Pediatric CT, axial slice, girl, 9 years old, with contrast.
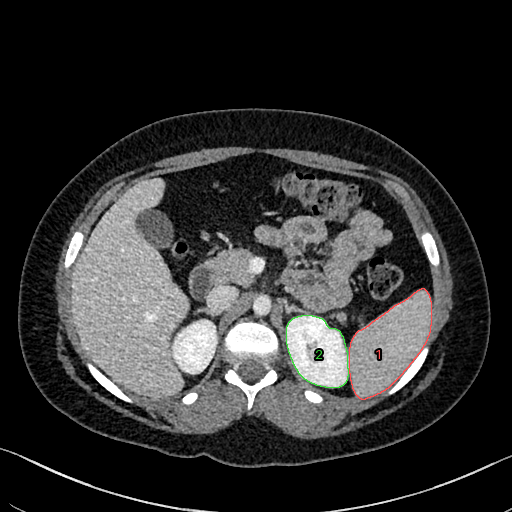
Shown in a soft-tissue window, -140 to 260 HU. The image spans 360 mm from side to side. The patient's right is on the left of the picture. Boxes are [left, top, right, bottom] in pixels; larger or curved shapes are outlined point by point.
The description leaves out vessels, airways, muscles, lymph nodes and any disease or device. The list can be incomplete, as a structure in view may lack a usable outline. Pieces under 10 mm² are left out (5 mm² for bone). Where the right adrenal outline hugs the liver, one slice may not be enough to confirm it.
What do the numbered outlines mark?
1: spleen
2: left kidney
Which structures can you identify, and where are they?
| Structure | Location |
|---|---|
| Liver | outline 155,177 161,177 165,182 163,197 158,205 140,209 132,224 160,255 172,282 185,294 189,307 169,341 171,358 182,380 181,390 173,395 150,398 116,381 89,354 76,333 70,288 78,259 104,215 130,188 |
| Gallbladder | [134, 210, 173, 248] |
| Right kidney | [171, 319, 217, 375] |
| Large intestine | [172, 240, 188, 259]; outline 292,170 311,173 318,178 353,182 361,187 363,198 348,219 343,221 321,219 294,197 274,186 273,181 275,178; [367, 256, 404, 300] |
| Duodenum | [188, 261, 213, 299] |
| Right adrenal gland | [193, 308, 214, 317] |
| Pancreas | [209, 248, 256, 287]; [329, 312, 347, 325]; [351, 316, 364, 327] |
| Spinal canal | [239, 360, 264, 381] |
| Small intestine | outline 297,216 310,216 323,222 327,229 325,239 322,241 305,242 301,253 287,258 282,249 266,245 260,242 254,235 254,229 262,224 278,229 285,220; outline 359,208 378,216 383,226 392,233 392,239 383,247 377,246 370,256 356,264 348,277 352,299 347,305 326,312 314,311 296,299 292,291 281,283 280,278 289,265 296,269 322,272 336,236 351,224 352,215 |
| Left adrenal gland | [285, 303, 311, 314] |
| Left kidney | outline 301,315 322,318 330,328 340,331 347,351 348,368 347,380 343,385 339,387 316,385 298,373 288,352 286,326 292,318 |
| Spleen | outline 421,288 427,291 431,301 431,325 425,344 388,388 365,399 359,398 352,388 349,373 349,347 353,336 |
| Skeleton | outline 76,232 79,232 83,236 81,245 73,261 66,267 66,253 70,242; outline 89,364 113,383 130,401 126,401 118,397 105,388 93,376 88,366; [182, 392, 197, 404]; outline 229,370 233,370 237,376 245,384 249,386 253,386 259,382 270,370 273,370 276,373 276,378 272,383 264,386 256,392 251,407 248,408 248,397 244,391 237,385 230,383 225,378 225,375; [226, 322, 277, 355]; [305, 390, 321, 402]; outline 425,348 427,349 427,353 419,369 405,384 397,390 390,393 392,388 400,380 407,369; outline 426,233 428,233 432,237 437,250 438,262 435,265 430,261 422,241 422,236 |
| Outer skin contour | outline 235,108 314,112 370,128 414,156 440,182 463,216 475,241 487,285 487,348 477,375 461,398 439,419 414,435 379,449 326,461 238,467 206,457 168,455 91,431 54,407 32,379 20,346 18,297 28,248 52,201 87,164 128,134 173,116 |